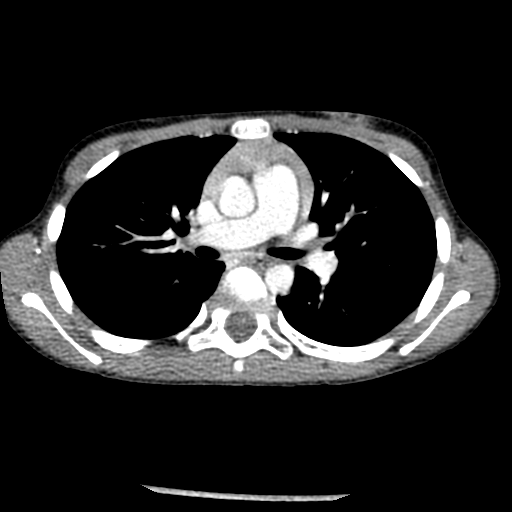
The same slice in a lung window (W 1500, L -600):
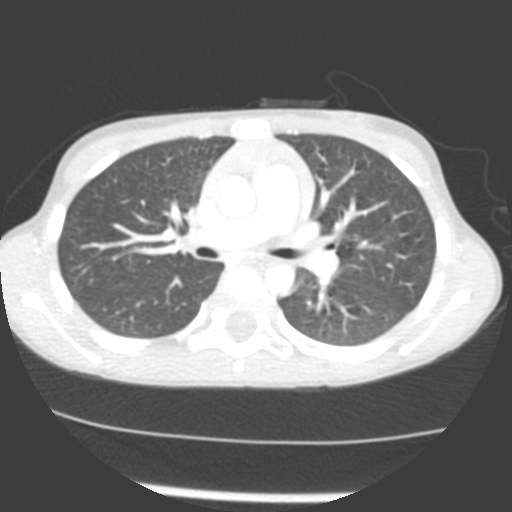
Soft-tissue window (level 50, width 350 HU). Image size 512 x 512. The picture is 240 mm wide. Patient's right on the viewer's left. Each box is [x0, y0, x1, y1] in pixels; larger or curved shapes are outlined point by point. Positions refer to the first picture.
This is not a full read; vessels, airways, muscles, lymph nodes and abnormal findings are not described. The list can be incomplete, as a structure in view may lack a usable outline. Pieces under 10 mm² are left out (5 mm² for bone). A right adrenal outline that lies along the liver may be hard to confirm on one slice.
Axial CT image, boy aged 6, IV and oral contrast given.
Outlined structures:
| Label | Position |
|---|---|
| Vertebral canal | [224, 310, 257, 342] |
| Right lung | outline 215,135 229,136 234,143 205,177 199,200 184,216 186,229 180,233 168,227 155,236 133,235 134,240 167,243 146,249 150,254 174,254 178,251 194,254 201,246 211,248 224,266 215,289 201,303 193,319 169,335 140,338 108,331 80,308 60,273 57,244 68,205 85,183 132,150 186,136 208,138 with a hole 173,204 182,217 177,224 170,215 |
| Left lung | [274, 248, 302, 259]; outline 302,132 344,136 386,156 419,190 433,220 435,260 421,299 388,331 359,345 333,345 305,335 287,321 277,302 279,297 291,291 296,268 312,272 323,289 338,267 335,252 325,247 335,237 322,235 318,223 310,215 315,191 312,175 300,156 276,137 281,133 |
| Thymus | outline 240,139 274,139 285,144 299,157 310,176 313,188 309,211 304,210 302,207 300,189 293,168 286,161 278,159 265,161 246,172 228,172 212,194 204,191 204,184 214,166 |
| Esophagus | [248, 253, 275, 270] |
| Bone | outline 29,292 36,294 41,299 53,318 74,342 85,350 98,356 101,361 97,364 92,362 60,333 51,320 44,313 34,307 25,305 22,301 22,296; [47, 205, 64, 241]; outline 52,271 54,271 60,277 71,298 70,313 67,312 60,305 52,289 50,281 50,273; [86, 151, 118, 177]; outline 93,330 99,330 123,338 141,340 145,341 146,343 140,349 134,352 115,352 102,347 92,335; outline 203,304 205,305 206,309 206,316 202,323 193,327 182,338 178,339 176,336 190,327 190,325 199,314; outline 217,308 229,311 225,318 223,329 235,343 239,344 248,340 258,326 256,314 265,314 268,317 270,327 289,344 291,353 285,359 282,359 265,348 260,348 242,357 227,354 218,347 205,347 195,351 192,350 188,340 191,336 203,332 210,326 212,323 212,313; [224, 267, 267, 301]; [232, 119, 268, 138]; [234, 360, 242, 370]; [271, 296, 274, 303]; outline 279,312 285,321 296,331 311,340 323,344 337,347 358,347 387,339 391,339 392,342 377,356 358,362 335,361 310,355 301,350 280,330 278,325; outline 391,153 403,160 415,171 422,184 421,185 418,185 412,181 395,164 390,157; outline 460,290 465,290 469,293 468,300 451,309 439,320 432,330 417,345 406,354 402,354 400,352 400,349 406,344 414,341 419,337 443,311 453,295; outline 439,273 443,274 442,288 440,290 439,295 428,313 419,321 415,321 418,308 422,299 433,279; [436, 217, 450, 262] |
| Body surface (skin) | outline 248,110 367,114 401,124 421,137 435,157 457,212 487,246 497,265 497,298 473,332 440,355 383,377 340,385 286,387 161,385 124,381 65,367 29,346 15,331 1,303 0,240 2,235 26,222 40,209 60,164 71,148 89,134 119,122 |